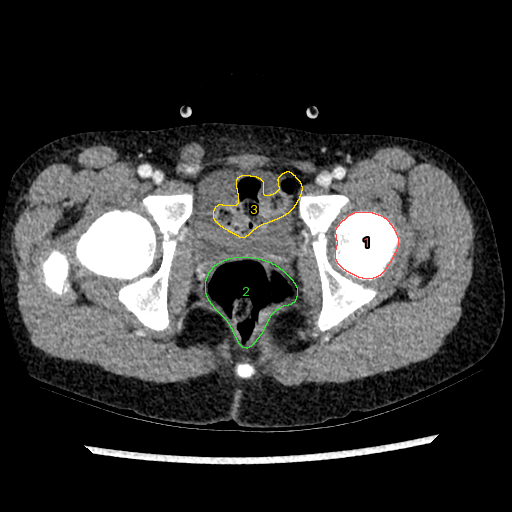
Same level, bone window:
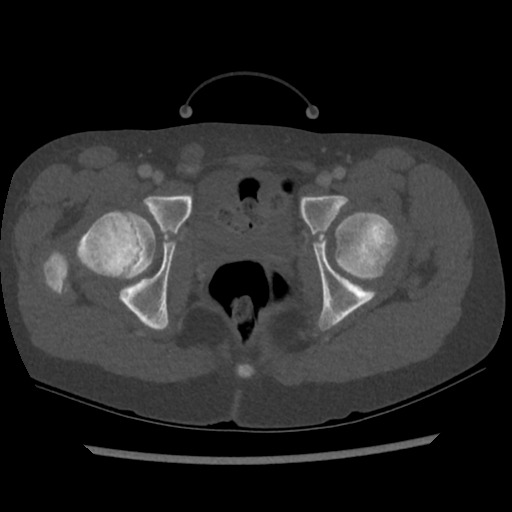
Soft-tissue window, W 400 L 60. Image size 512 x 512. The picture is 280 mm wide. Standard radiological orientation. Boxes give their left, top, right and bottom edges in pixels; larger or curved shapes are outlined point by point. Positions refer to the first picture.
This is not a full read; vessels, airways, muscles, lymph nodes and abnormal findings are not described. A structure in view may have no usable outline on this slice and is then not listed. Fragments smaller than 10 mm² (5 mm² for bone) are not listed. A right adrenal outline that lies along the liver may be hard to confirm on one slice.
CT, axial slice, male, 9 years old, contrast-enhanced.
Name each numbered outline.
1: left femoral head
2: rectum
3: large intestine
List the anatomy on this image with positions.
[{"structure": "large intestine", "location": ["outline (286, 171) (295, 175) (302, 186) (299, 199) (288, 213) (258, 226) (245, 237) (239, 237) (228, 231) (214, 220) (215, 206) (218, 204) (235, 205) (238, 202) (237, 177) (250, 175) (260, 178) (263, 181) (263, 193) (269, 195) (279, 188) (277, 179)"]},
{"structure": "urinary bladder", "location": ["outline (222, 169) (257, 170) (275, 176) (276, 189) (266, 193) (265, 181) (261, 175) (237, 174) (233, 179) (237, 201) (218, 201) (211, 209) (211, 218) (222, 230) (244, 240) (258, 228) (291, 215) (292, 233) (297, 241) (296, 258) (292, 265) (282, 265) (252, 254) (229, 255) (208, 265) (200, 265) (195, 260) (199, 181) (204, 174)"]},
{"structure": "rectum", "location": ["outline (233, 257) (253, 257) (271, 262) (282, 269) (297, 287) (295, 301) (277, 309) (256, 341) (247, 348) (238, 343) (229, 324) (213, 307) (205, 293) (208, 272) (217, 263)"]},
{"structure": "right femoral head", "location": ["outline (50, 250) (55, 250) (63, 254) (69, 261) (69, 271) (63, 280) (61, 292) (58, 294) (48, 288) (45, 284) (43, 265) (44, 261) (48, 257)", "outline (113, 210) (126, 210) (139, 214) (146, 219) (155, 234) (156, 246) (151, 261) (140, 273) (129, 279) (95, 273) (84, 266) (75, 253) (79, 240) (91, 225)"]},
{"structure": "left femoral head", "location": ["outline (354, 212) (372, 212) (383, 216) (392, 225) (398, 237) (398, 246) (391, 261) (380, 275) (373, 278) (358, 277) (343, 269) (335, 259) (337, 244) (335, 229) (342, 220)"]},
{"structure": "other bones", "location": ["left=62, top=284, right=68, bottom=291", "outline (178, 194) (191, 195) (192, 209) (177, 233) (169, 234) (168, 238) (174, 240) (176, 244) (166, 291) (168, 324) (162, 330) (155, 330) (144, 325) (118, 296) (124, 286) (143, 277) (153, 276) (162, 263) (164, 235) (143, 200) (148, 196)", "left=237, top=364, right=253, bottom=376", "outline (308, 195) (342, 195) (348, 199) (324, 232) (326, 257) (331, 267) (340, 275) (375, 292) (367, 303) (336, 325) (324, 330) (318, 325) (322, 310) (322, 288) (312, 244) (318, 239) (318, 234) (312, 234) (300, 214) (300, 199)"]},
{"structure": "skin surface", "location": ["outline (186, 123) (249, 124) (326, 134) (396, 136) (431, 144) (450, 155) (477, 186) (487, 207) (497, 244) (505, 302) (499, 331) (490, 350) (463, 373) (413, 397) (373, 411) (301, 427) (244, 427) (227, 423) (187, 425) (161, 421) (91, 401) (37, 379) (22, 358) (1, 298) (1, 213) (18, 168) (35, 151) (65, 136) (94, 131) (159, 130)"]}]